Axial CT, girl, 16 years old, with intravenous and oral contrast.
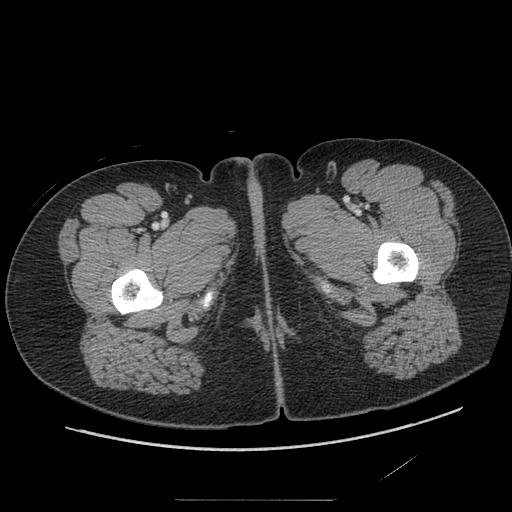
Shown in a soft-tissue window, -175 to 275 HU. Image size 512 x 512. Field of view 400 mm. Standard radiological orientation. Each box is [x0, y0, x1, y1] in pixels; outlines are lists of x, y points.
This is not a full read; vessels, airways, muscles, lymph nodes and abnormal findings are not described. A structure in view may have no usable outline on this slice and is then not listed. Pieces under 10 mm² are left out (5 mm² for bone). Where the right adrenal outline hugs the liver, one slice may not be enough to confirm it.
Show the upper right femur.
At [112, 269, 162, 313]; area 9.8 cm².
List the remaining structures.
Remaining bones: [205, 294, 211, 302]; [373, 241, 418, 283]
Body surface (skin): outline 344,138 371,141 397,138 436,150 469,171 497,206 510,232 510,291 497,338 481,368 416,401 355,417 327,421 293,421 278,417 249,427 178,429 129,421 93,409 51,389 27,366 16,344 6,310 6,281 24,232 40,207 61,187 79,176 113,164 173,160 206,172 231,157 272,153 296,160 318,144